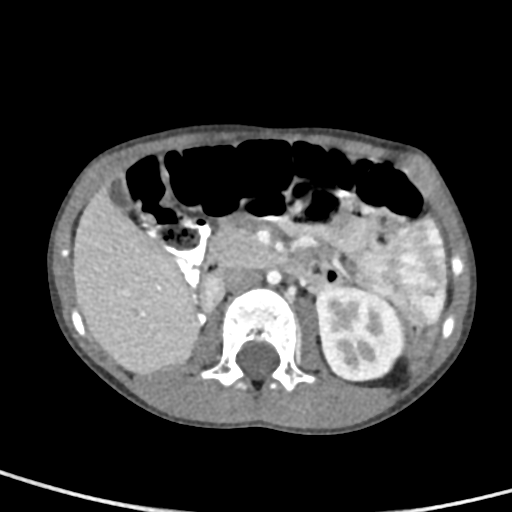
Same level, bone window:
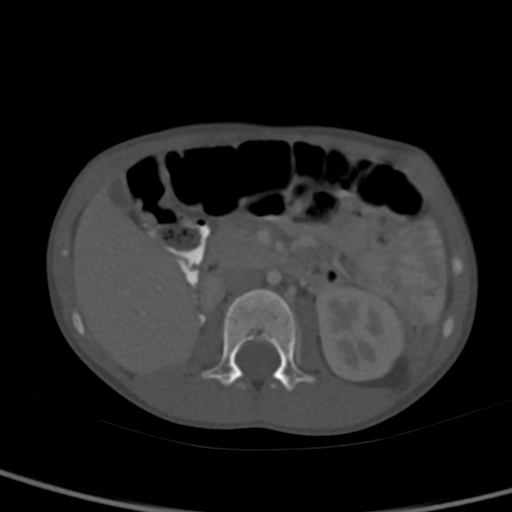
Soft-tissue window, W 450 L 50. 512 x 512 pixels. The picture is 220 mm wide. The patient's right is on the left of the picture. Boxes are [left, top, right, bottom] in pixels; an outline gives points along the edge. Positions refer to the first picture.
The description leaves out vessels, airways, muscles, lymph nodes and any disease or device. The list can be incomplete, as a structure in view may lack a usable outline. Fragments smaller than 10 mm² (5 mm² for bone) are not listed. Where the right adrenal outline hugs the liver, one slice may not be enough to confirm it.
CT, axial slice, boy, 5 years old, with contrast.
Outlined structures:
| Organ or tissue | Where |
|---|---|
| Liver | outline 100,186 106,198 163,249 179,268 198,322 193,347 179,365 149,374 125,368 97,341 84,316 74,286 74,244 80,220 |
| Gallbladder | [106, 174, 131, 209] |
| Large intestine | outline 268,137 293,138 337,148 347,156 349,171 335,185 295,177 282,191 270,191 246,199 238,210 212,231 197,288 198,304 206,317 202,328 176,259 134,219 133,201 125,184 124,170 154,152; [406, 338, 432, 377] |
| Duodenum | [200, 248, 225, 312]; [282, 260, 324, 279] |
| Pancreas | [214, 228, 281, 268] |
| Small intestine | outline 357,156 380,156 397,162 414,179 429,206 441,236 447,272 447,302 433,343 418,335 411,337 395,307 380,295 358,285 352,278 352,264 335,248 322,248 319,241 310,236 285,236 265,228 222,225 242,209 245,201 281,193 298,179 330,188 337,186 348,176 352,159; [316, 262, 342, 289] |
| Spinal canal | [238, 342, 278, 377] |
| Left kidney | outline 344,286 381,298 392,307 401,322 403,350 391,368 379,377 345,379 332,370 322,349 317,299 331,288 |
| Bones | [72, 311, 84, 334]; outline 254,289 271,290 287,303 296,325 293,361 304,374 312,376 313,381 299,381 288,390 273,377 272,374 280,364 280,357 271,343 258,338 264,331 262,327 249,330 246,335 253,334 254,337 246,340 235,355 235,362 242,372 237,381 245,385 244,389 235,387 234,383 225,385 216,378 202,377 202,373 212,369 222,356 223,325 228,307 237,297; [443, 317, 453, 337]; [452, 257, 462, 274] |
| Skin surface | outline 208,124 235,124 265,131 347,130 406,144 424,153 434,163 465,221 475,257 477,283 473,318 465,342 444,374 420,397 380,422 341,434 310,435 257,427 197,427 165,419 135,404 99,377 75,352 56,319 47,273 50,233 68,190 90,161 116,145 171,129 |